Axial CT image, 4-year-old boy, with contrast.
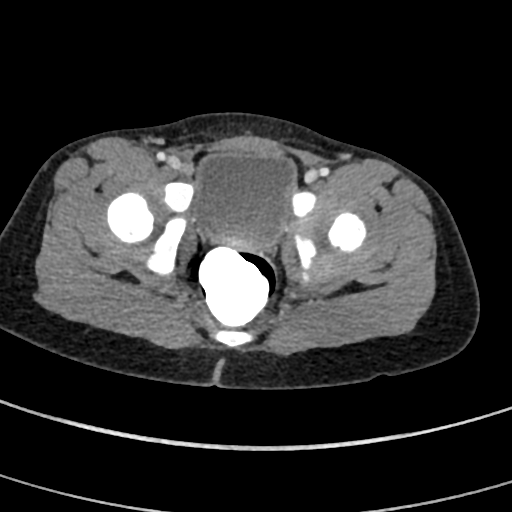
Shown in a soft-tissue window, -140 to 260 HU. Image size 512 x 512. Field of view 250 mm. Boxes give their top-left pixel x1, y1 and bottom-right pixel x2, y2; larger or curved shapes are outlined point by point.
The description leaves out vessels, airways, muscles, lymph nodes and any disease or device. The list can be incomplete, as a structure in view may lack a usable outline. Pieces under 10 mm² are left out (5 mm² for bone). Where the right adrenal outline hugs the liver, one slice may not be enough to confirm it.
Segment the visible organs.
| Structure | Location |
|---|---|
| Bladder | outline [213, 153, 278, 156, 290, 167, 290, 190, 283, 229, 270, 245, 245, 247, 214, 241, 202, 233, 196, 217, 197, 176, 202, 160] |
| Rectum | outline [219, 245, 251, 249, 265, 254, 277, 273, 277, 288, 273, 297, 249, 323, 241, 327, 228, 327, 218, 321, 206, 307, 200, 293, 200, 265, 206, 253] |
| Head of the right femur | outline [124, 194, 132, 194, 140, 197, 152, 217, 153, 225, 151, 231, 140, 241, 125, 241, 121, 239, 111, 227, 109, 220, 110, 206, 117, 198] |
| Head of the left femur | outline [344, 213, 351, 213, 357, 216, 364, 223, 366, 230, 365, 236, 362, 241, 356, 247, 349, 250, 342, 250, 337, 248, 332, 244, 328, 237, 328, 231, 330, 227, 337, 218] |
| Remaining bones | outline [175, 218, 182, 218, 185, 221, 185, 226, 177, 244, 173, 260, 173, 268, 168, 273, 162, 274, 151, 269, 148, 266, 148, 260, 155, 252, 154, 247, 156, 242, 164, 233, 167, 223]; outline [170, 183, 189, 184, 192, 187, 193, 192, 189, 204, 182, 211, 176, 211, 172, 209, 164, 200, 165, 187]; x1=216 y1=331 x2=251 y2=345; outline [303, 192, 312, 194, 315, 197, 315, 201, 311, 210, 301, 217, 295, 214, 294, 212, 293, 197, 295, 194]; x1=296 y1=236 x2=315 y2=268 |
| Body surface (skin) | outline [213, 112, 248, 112, 295, 122, 386, 156, 426, 181, 448, 207, 475, 276, 479, 316, 468, 343, 453, 357, 432, 367, 352, 387, 292, 393, 243, 393, 171, 387, 117, 377, 69, 363, 1, 333, 1, 225, 11, 215, 43, 163, 60, 148, 86, 136, 154, 126] |